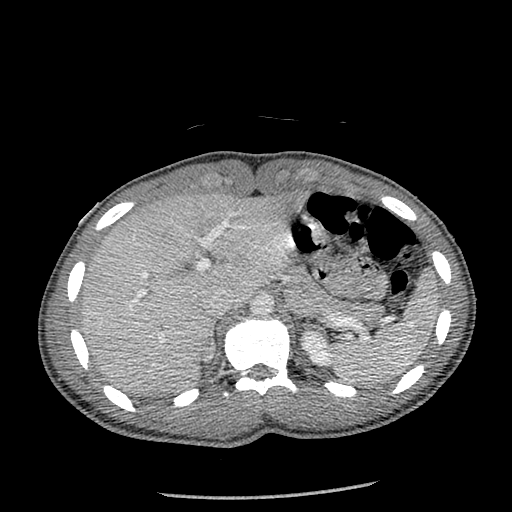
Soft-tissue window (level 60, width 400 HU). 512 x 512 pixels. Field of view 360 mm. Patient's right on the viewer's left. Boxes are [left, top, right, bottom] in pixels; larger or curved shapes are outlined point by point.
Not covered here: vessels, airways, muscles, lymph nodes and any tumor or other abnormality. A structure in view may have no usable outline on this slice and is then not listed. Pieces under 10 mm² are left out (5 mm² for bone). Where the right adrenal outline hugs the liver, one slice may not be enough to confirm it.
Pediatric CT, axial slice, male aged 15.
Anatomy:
Vertebral canal: outline 258,365 267,367 270,371 269,374 260,379 251,376 249,374 250,369
Liver: outline 300,190 306,191 306,195 285,225 286,261 281,275 254,290 234,311 210,322 204,337 199,377 192,386 168,395 136,395 117,387 101,372 84,332 82,291 92,257 107,234 123,218 152,202 179,194 257,197
Spleen: outline 428,265 433,270 437,286 437,310 429,337 415,361 394,377 377,383 355,383 338,376 332,368 334,346 339,342 366,340 394,322 412,296 423,268
Stomach: outline 297,214 302,214 308,217 323,234 327,243 327,250 322,255 312,259 297,259 289,253 288,225 291,219
Pancreas: outline 297,265 303,266 310,277 333,298 364,303 374,307 379,313 379,326 370,328 355,317 340,311 331,311 315,317 301,318 295,315 286,303 284,291 288,275 292,268
Small bowel: outline 332,249 349,256 367,258 376,263 386,276 383,298 374,300 338,297 315,279 308,267 308,263 327,256
Large bowel: outline 316,190 373,202 392,212 415,231 422,245 422,263 411,289 400,303 395,306 388,303 388,274 379,263 370,256 349,254 340,249 304,211 306,199
Right adrenal: outline 212,331 214,341 214,354 209,361 205,362 203,359 203,353
Left adrenal: [295, 322, 312, 330]
Left kidney: outline 310,330 316,330 320,332 327,340 329,345 330,357 329,363 325,367 321,367 313,363 307,357 302,349 300,338 302,334
Bone: outline 79,262 83,264 83,278 75,298 73,300 70,300 67,295 68,278 73,267; outline 73,331 78,332 85,342 88,354 86,367 82,366 74,351 70,336; outline 121,203 129,203 131,204 131,207 123,215 109,225 99,228 97,225 101,217 109,209; outline 106,386 111,386 123,393 130,401 133,410 129,411 124,409 111,401 106,396 104,391 104,388; outline 192,389 197,391 197,396 195,399 187,405 177,406 174,402 175,398 181,393; outline 250,319 278,320 285,326 289,337 285,369 294,389 276,385 268,388 264,393 259,393 253,389 242,390 236,387 236,383 244,376 263,381 272,378 277,372 273,367 264,363 256,363 244,373 236,369 228,359 225,347 227,332 237,324; outline 328,382 336,382 350,386 354,389 355,392 350,397 341,397 335,395 326,387 326,384; outline 385,197 395,198 404,203 414,213 415,217 413,219 408,219 397,214 384,204 383,198; outline 417,366 421,366 423,368 423,371 417,380 404,390 396,393 394,392 396,386 402,377 407,372; outline 434,252 439,252 449,264 451,276 448,282 446,282 436,270 432,259 432,254; outline 445,310 450,314 450,324 445,339 440,343 438,342 436,335 436,324 439,315
Body surface (skin): outline 221,150 254,154 300,150 345,160 396,182 425,204 446,226 463,255 473,284 475,322 469,345 458,366 424,403 388,424 353,435 302,439 269,434 238,447 220,448 149,441 115,433 88,418 59,392 40,355 38,315 50,275 78,223 93,206 127,182 180,160